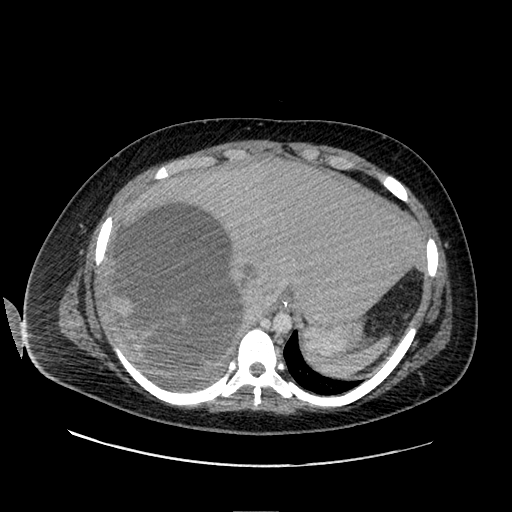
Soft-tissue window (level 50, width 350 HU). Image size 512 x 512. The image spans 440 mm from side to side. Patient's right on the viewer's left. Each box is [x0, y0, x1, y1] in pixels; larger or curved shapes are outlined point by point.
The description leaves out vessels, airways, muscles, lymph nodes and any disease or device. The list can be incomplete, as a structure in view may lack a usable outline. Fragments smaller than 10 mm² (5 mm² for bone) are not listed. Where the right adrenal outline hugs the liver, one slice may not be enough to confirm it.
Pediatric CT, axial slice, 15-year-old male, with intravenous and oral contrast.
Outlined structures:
Liver at outline 270,156 284,156 312,166 404,218 421,236 423,270 412,265 367,311 339,324 315,325 305,321 288,285 242,335 225,369 214,382 190,391 164,388 126,358 108,316 102,272 114,221 129,203 165,180 183,174 231,168. The vertebral canal is at outline 255,362 258,362 263,365 264,369 260,375 253,374 249,370 250,365. Esophagus: outline 284,295 289,295 292,299 292,307 289,311 283,310 277,306 277,301. Left lung at outline 294,333 297,335 297,344 301,356 312,370 332,380 351,382 353,385 339,393 330,394 317,393 300,385 288,370 288,366 284,358 284,347. Stomach: outline 358,319 363,320 363,335 355,346 343,354 332,356 312,353 302,344 302,333 304,328 307,326 320,328 337,327 349,324. Spleen: outline 389,334 391,335 392,339 386,348 372,362 351,375 331,376 324,374 314,368 306,357 307,354 311,354 325,358 340,358 365,348. Bone: outline 108,218 111,219 111,229 103,258 99,263 97,263 95,258 97,238 102,225; outline 411,329 415,331 411,343 393,369 362,396 335,406 313,404 300,399 294,393 285,397 269,385 260,387 260,401 255,404 255,386 251,384 243,384 227,396 219,394 211,400 195,404 174,404 160,399 143,387 126,369 117,352 119,350 141,375 160,389 173,393 193,393 208,388 226,375 227,384 239,368 241,341 252,330 260,330 271,340 275,354 274,370 283,381 291,382 310,395 329,398 343,396 373,377 with a hole 255,361 261,362 266,369 257,378 248,369; [156, 168, 167, 178]; [229, 362, 235, 370]; [278, 364, 282, 368]; outline 388,177 394,179 403,187 406,193 406,199 403,200 399,198 384,184 384,181; outline 429,240 432,240 435,244 438,254 437,267 433,275 429,273 427,268 426,248. Body surface (skin) at outline 210,118 329,120 354,124 394,138 427,163 443,185 459,217 477,290 477,336 473,355 464,374 452,387 406,411 364,425 320,433 236,435 185,429 132,415 64,387 34,366 16,344 8,308 19,305 24,299 36,256 65,206 109,158 135,140 166,126.